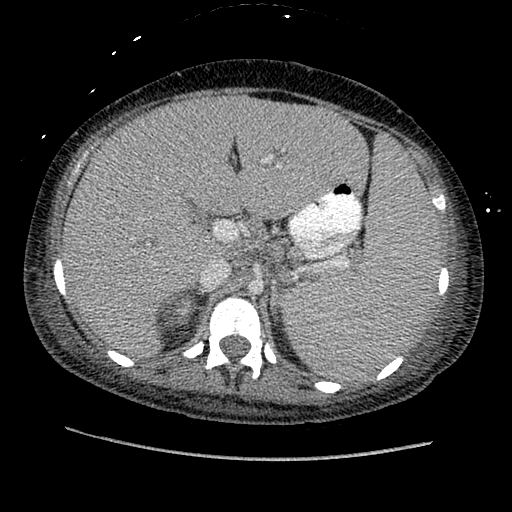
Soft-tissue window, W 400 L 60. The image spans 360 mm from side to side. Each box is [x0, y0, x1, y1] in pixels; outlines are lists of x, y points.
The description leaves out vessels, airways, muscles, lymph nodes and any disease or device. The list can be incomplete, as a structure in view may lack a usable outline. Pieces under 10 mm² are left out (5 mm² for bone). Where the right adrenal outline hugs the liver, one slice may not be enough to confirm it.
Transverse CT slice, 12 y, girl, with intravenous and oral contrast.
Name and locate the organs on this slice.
Liver at outline 226,95 326,108 348,120 365,139 369,149 365,191 361,195 351,185 340,181 281,219 248,213 212,218 207,228 222,255 204,267 194,286 171,295 159,306 157,316 163,345 149,355 133,355 115,349 85,324 64,278 64,223 76,186 98,148 140,116 178,102. The right kidney is at [169, 298, 195, 326]. Spinal canal: [219, 335, 250, 360]. Left adrenal gland at [271, 286, 279, 318]. Spleen: outline 379,132 391,134 405,149 433,204 442,248 438,287 418,333 397,357 367,379 339,379 310,369 300,359 286,331 281,299 288,286 345,272 362,254 371,147. Stomach at outline 338,184 348,185 359,196 363,207 361,228 352,242 340,253 319,260 309,260 290,240 286,224 293,214. Bones at [54, 260, 65, 294]; outline 110,350 129,358 133,362 133,364 130,366 123,366 114,361 108,354 108,351; [184, 342, 203, 358]; outline 228,298 238,298 246,301 257,313 260,326 259,338 261,340 259,353 262,362 259,374 255,378 252,377 252,368 240,361 250,350 251,344 247,338 238,333 222,334 216,340 218,348 227,361 211,368 206,368 205,366 210,353 210,319 216,306; [264, 343, 276, 363]; [315, 381, 340, 392]; outline 398,357 400,357 402,361 397,368 389,375 378,379 378,374 389,363; [432, 195, 444, 209]; [438, 268, 448, 294]. Skin surface: outline 236,58 297,62 350,78 378,91 417,123 459,178 475,214 481,241 481,309 473,334 461,354 413,397 377,411 326,423 238,425 203,421 152,409 104,391 62,367 40,341 24,297 24,254 40,186 61,146 86,120 122,96 178,70.